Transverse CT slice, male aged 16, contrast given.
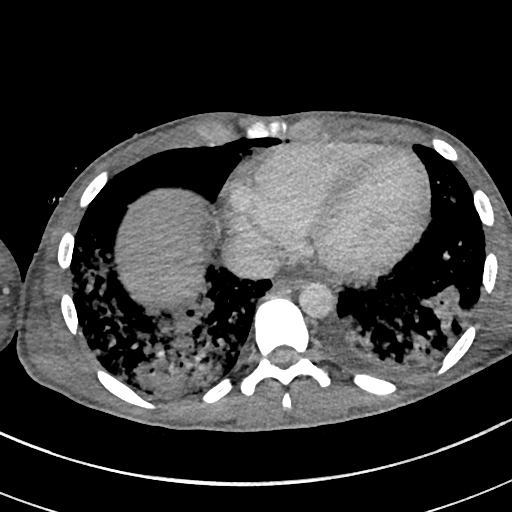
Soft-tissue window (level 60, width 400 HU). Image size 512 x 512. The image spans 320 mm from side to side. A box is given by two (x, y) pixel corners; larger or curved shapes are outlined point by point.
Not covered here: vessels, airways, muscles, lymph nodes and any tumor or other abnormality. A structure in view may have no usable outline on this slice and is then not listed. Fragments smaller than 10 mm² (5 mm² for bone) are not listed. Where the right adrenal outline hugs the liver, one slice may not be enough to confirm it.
On this slice:
Spinal canal: (272, 345)-(294, 367). Right lung at outline (241, 138) (268, 138) (271, 142) (265, 146) (252, 146) (247, 153) (241, 152) (213, 200) (181, 186) (155, 187) (139, 195) (126, 205) (111, 250) (102, 256) (96, 250) (93, 265) (82, 264) (77, 275) (71, 264) (80, 223) (90, 203) (117, 174) (160, 152) (178, 148) (213, 148); outline (112, 277) (115, 277) (127, 296) (151, 322) (150, 329) (138, 330) (135, 333) (134, 341) (128, 348) (131, 351) (137, 351) (141, 356) (134, 365) (126, 365) (123, 355) (105, 360) (104, 357) (117, 343) (115, 336) (112, 333) (106, 335) (105, 348) (93, 345) (90, 342) (93, 336) (84, 332) (84, 326) (78, 319) (75, 294) (82, 287) (86, 294) (93, 290) (97, 291) (99, 298) (93, 299) (90, 305) (93, 310) (97, 311) (100, 318) (113, 321) (120, 330) (126, 325) (122, 320) (124, 314) (118, 307) (116, 298) (106, 299) (104, 297) (109, 280); outline (210, 267) (217, 271) (224, 268) (240, 281) (250, 280) (257, 282) (267, 280) (270, 282) (270, 286) (263, 294) (252, 297) (250, 300) (253, 304) (253, 315) (249, 331) (243, 341) (240, 341) (232, 333) (226, 335) (221, 333) (215, 336) (210, 332) (210, 329) (215, 324) (214, 322) (211, 324) (208, 322) (215, 309) (215, 301) (210, 295) (212, 283) (207, 277) with a hole (233, 311) (238, 312) (238, 317) (231, 324) (227, 319). Left lung: outline (418, 144) (433, 149) (450, 161) (466, 181) (483, 230) (485, 258) (479, 295) (473, 304) (463, 307) (460, 293) (453, 285) (422, 301) (439, 321) (444, 343) (439, 348) (434, 347) (427, 337) (415, 334) (411, 347) (397, 360) (386, 343) (373, 341) (371, 334) (355, 319) (340, 316) (337, 304) (339, 295) (347, 288) (372, 288) (381, 277) (390, 273) (420, 240) (430, 222) (430, 181) (424, 164) (413, 149). Heart at outline (294, 142) (391, 144) (407, 148) (416, 156) (427, 178) (429, 216) (419, 238) (398, 262) (385, 271) (361, 278) (327, 273) (311, 265) (285, 269) (268, 277) (248, 278) (226, 267) (221, 249) (220, 213) (226, 182) (244, 161) (268, 148). The esophagus is at (272, 279)-(299, 297). Liver: outline (157, 189) (185, 190) (199, 196) (204, 206) (203, 276) (196, 296) (184, 305) (159, 306) (138, 301) (126, 288) (115, 263) (118, 233) (130, 206). The skeleton is at (58, 233)-(73, 267); (61, 294)-(77, 333); outline (104, 172) (106, 175) (105, 183) (93, 198) (87, 204) (82, 206) (80, 204) (80, 201) (85, 189) (97, 176); outline (99, 371) (102, 371) (121, 382) (144, 401) (151, 404) (153, 407) (147, 408) (130, 403) (112, 393) (99, 380); outline (225, 379) (229, 381) (231, 386) (228, 392) (214, 402) (209, 403) (205, 401) (203, 398) (205, 394); outline (264, 358) (268, 360) (272, 365) (283, 370) (297, 363) (300, 359) (307, 358) (313, 365) (319, 368) (327, 376) (329, 383) (326, 386) (322, 386) (312, 375) (309, 374) (298, 374) (286, 384) (282, 383) (277, 378) (270, 376) (264, 377) (258, 381) (254, 386) (253, 392) (250, 395) (246, 395) (242, 392) (242, 383) (256, 369) (259, 363); (248, 123)-(268, 136); (255, 298)-(308, 355); (271, 123)-(278, 134); (282, 394)-(290, 407); (354, 374)-(395, 394); (433, 139)-(456, 159); outline (471, 327) (474, 329) (474, 337) (469, 347) (454, 364) (445, 371) (439, 373) (447, 354) (463, 334); (474, 190)-(493, 225); (483, 254)-(497, 292). Outer skin contour: outline (313, 110) (370, 112) (425, 122) (455, 137) (479, 160) (511, 213) (510, 357) (429, 397) (380, 415) (307, 429) (238, 432) (163, 429) (90, 409) (34, 380) (12, 349) (1, 349) (1, 244) (20, 264) (27, 263) (57, 201) (97, 158) (138, 132) (195, 114) (241, 112) (279, 116).